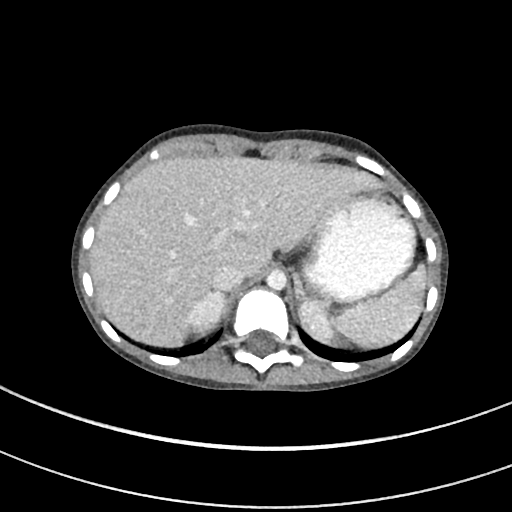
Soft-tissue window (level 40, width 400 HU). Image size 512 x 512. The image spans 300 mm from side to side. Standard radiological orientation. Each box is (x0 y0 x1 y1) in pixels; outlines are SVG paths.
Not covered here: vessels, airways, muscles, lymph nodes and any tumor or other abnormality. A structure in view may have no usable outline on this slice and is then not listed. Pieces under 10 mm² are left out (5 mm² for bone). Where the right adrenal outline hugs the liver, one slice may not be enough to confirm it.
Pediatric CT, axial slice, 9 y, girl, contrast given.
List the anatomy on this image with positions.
| Structure | Location |
|---|---|
| Spinal canal | (244 329 275 355) |
| Right lung | (193 348 202 352) |
| Left lung | outline M304 338H307L324 348L342 353L367 352L395 345L396 347L383 355L371 359H365L360 361H335L322 357L312 351L304 342Z |
| Liver | outline M186 156L264 159L354 169L373 176L383 187L355 189L339 197L302 240L275 250L257 273L228 291L215 289L196 300L184 318L186 336L181 345H155L128 335L105 314L94 289L90 247L102 213L138 172L160 160Z |
| Spleen | outline M420 261L424 263L426 269L423 304L418 318L402 337L381 347L362 349L333 325L331 317L338 309L383 294L400 282Z |
| Stomach | outline M359 190L385 192L406 210L415 226V253L406 272L383 291L356 301H332L315 294L308 287L299 260L309 248L326 213L341 198Z |
| Left adrenal gland | (292 270 308 301) |
| Right kidney | (186 290 225 332) |
| Left kidney | outline M307 299L316 300L327 311L331 325L336 335V341L334 343L328 344L320 340L308 329L304 323L298 307L301 302Z |
| Bones | (82 228 94 248); (83 273 92 295); (101 321 119 341); (104 183 119 204); (150 355 179 365); (234 290 287 340); outline M281 350H285L291 356H299L302 359V361L299 365H295L291 361L274 362L264 371L261 372L251 364L239 361L235 357V354L238 351H244L263 359L266 356L273 353H277Z; (332 362 358 371); (357 156 383 174); (392 341 412 360); (403 195 420 217); (426 238 436 260); (427 287 437 310) |
| Skin surface | outline M192 124H221L263 131L321 130L350 136L377 151L422 196L445 238L447 281L443 303L429 335L406 362L378 377L332 389H212L175 381L143 369L116 353L101 339L80 304L72 278V245L80 219L102 185L145 143L167 130Z |